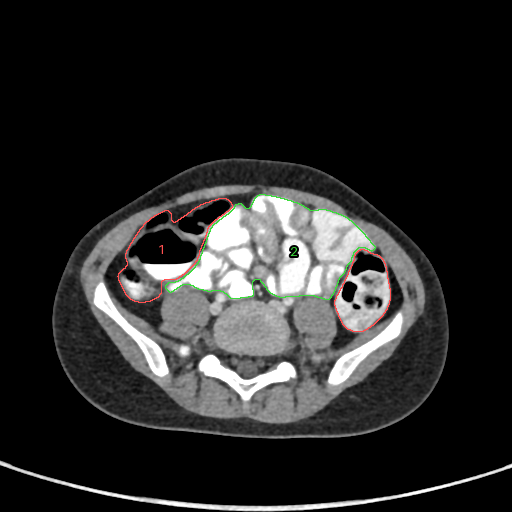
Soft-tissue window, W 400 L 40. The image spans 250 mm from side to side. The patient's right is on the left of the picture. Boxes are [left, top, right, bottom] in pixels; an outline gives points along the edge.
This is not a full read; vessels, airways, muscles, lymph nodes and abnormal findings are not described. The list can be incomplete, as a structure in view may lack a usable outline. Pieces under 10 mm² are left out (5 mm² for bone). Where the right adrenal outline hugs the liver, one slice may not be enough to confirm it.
Transverse CT slice, 5-year-old girl, contrast given.
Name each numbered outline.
1: large bowel
2: small bowel
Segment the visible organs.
| Organ or tissue | Where |
|---|---|
| Small bowel | outline 259,194 291,200 310,210 326,209 341,214 351,220 375,248 371,251 359,247 353,253 329,299 313,295 279,297 270,293 259,279 252,282 253,295 248,297 230,298 222,291 207,291 189,284 169,292 165,285 182,278 198,262 212,225 235,204 241,203 248,208 |
| Large bowel | outline 218,198 228,199 232,207 208,227 195,263 178,278 163,280 158,297 145,302 130,299 117,276 127,264 126,250 143,224 164,210 171,213 174,222 200,204; outline 360,249 377,254 383,259 390,288 390,300 383,315 373,325 363,331 352,331 342,324 334,300 344,282 355,253 |
| Bone | outline 100,284 104,286 111,302 120,315 132,327 159,347 163,354 167,367 165,374 156,374 150,367 138,343 112,317 96,305 94,302 94,294 97,286; outline 207,356 214,356 223,367 234,372 245,380 270,372 284,362 292,366 294,374 284,381 272,382 261,387 245,399 227,382 218,377 206,374 200,368 200,363; outline 398,315 401,317 401,326 397,335 378,346 366,355 344,380 339,383 331,383 329,377 338,360 345,354 373,339 381,333 |
| Body surface (skin) | outline 227,158 292,162 321,170 378,209 426,256 445,300 448,344 435,386 407,416 381,429 346,437 256,438 153,429 126,423 102,412 70,382 56,352 52,313 60,278 77,244 101,220 172,176 205,162 |